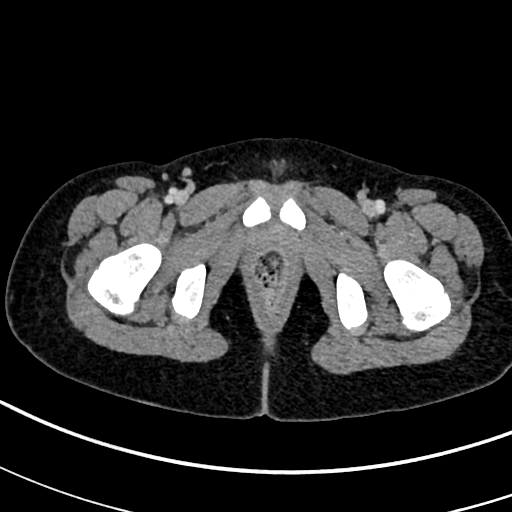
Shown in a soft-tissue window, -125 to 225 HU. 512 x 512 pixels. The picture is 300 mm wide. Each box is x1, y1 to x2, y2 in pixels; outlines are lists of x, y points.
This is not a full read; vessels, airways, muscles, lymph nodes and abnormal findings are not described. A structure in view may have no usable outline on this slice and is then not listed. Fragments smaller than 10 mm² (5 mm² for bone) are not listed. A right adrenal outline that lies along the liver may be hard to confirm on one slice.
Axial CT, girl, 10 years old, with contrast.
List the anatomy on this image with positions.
| Organ or tissue | Where |
|---|---|
| Right proximal femur | outline [143, 243, 157, 247, 161, 253, 161, 261, 133, 303, 132, 312, 126, 315, 115, 313, 92, 296, 88, 289, 88, 281, 104, 259] |
| Rectum | x1=249 y1=248 x2=290 y2=318 |
| Left proximal femur | outline [392, 260, 409, 262, 440, 282, 450, 303, 450, 310, 444, 318, 421, 330, 411, 330, 404, 324, 403, 316, 384, 278, 384, 267] |
| Other bones | x1=172 y1=264 x2=205 y2=318; x1=243 y1=197 x2=270 y2=226; x1=280 y1=198 x2=305 y2=229; x1=336 y1=273 x2=367 y2=328 |
| Outer skin contour | outline [262, 137, 297, 137, 322, 142, 407, 172, 451, 180, 487, 201, 510, 227, 511, 233, 510, 371, 482, 389, 416, 409, 288, 424, 269, 419, 199, 417, 137, 405, 61, 376, 37, 360, 19, 342, 2, 307, 8, 272, 31, 220, 61, 185, 83, 172, 108, 164, 167, 162, 212, 146] |